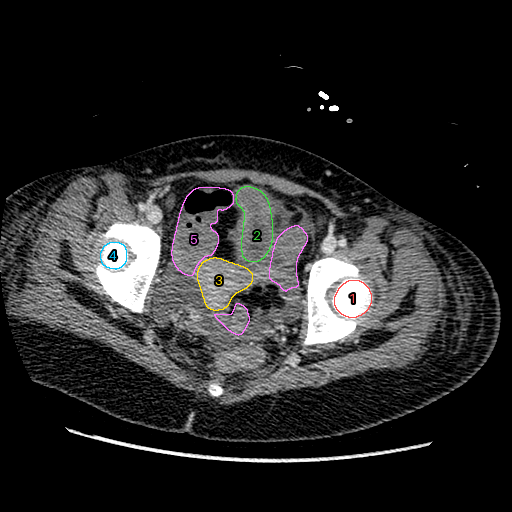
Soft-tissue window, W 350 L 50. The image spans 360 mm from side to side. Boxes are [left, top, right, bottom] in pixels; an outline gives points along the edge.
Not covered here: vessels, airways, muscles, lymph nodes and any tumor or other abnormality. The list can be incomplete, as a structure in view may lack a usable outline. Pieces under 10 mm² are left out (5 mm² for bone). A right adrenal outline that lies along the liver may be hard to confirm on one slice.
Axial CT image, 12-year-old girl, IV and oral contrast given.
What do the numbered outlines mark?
1: left femoral head
2: urinary bladder
3: uterus and cervix
4: right femoral head
5: large intestine
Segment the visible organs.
- Right femoral head: outline 109,242 119,242 123,244 126,249 126,261 121,267 116,269 106,267 102,264 100,259 100,252 103,246; about 3.1 cm² on this slice
- Gonads (ovaries): outline 169,268 172,269 176,276 178,292 171,315 166,323 161,327 157,324 153,314 153,294 156,284 166,270; outline 292,290 296,290 299,294 301,302 301,312 299,316 291,324 289,324 286,320 284,306; about 7.6 cm² on this slice
- Large intestine: outline 198,187 228,189 233,194 233,203 226,209 219,209 217,221 210,225 218,235 215,250 198,263 192,275 187,275 175,266 171,250 182,204 186,196; outline 236,303 243,305 247,309 249,316 249,321 245,329 241,334 238,335 228,330 214,315 230,314; outline 294,225 298,225 303,229 307,235 307,241 296,262 298,285 285,291 269,278 269,267 277,237 284,230; about 28.4 cm² on this slice
- Uterus and cervix: outline 213,257 243,266 252,273 251,283 246,288 237,292 226,307 218,310 213,310 206,306 197,280 197,271 201,263; about 10.2 cm² on this slice
- Rectum: outline 245,344 257,344 262,348 264,353 264,359 259,365 251,369 236,371 232,373 223,373 216,367 215,360 219,354 230,348; about 5.5 cm² on this slice
- Urinary bladder: outline 244,186 250,186 260,190 267,198 270,207 272,241 265,256 258,261 246,260 242,256 241,251 244,212 236,203 235,198 237,191; about 10.5 cm² on this slice
- Left femoral head: outline 348,280 359,280 363,282 369,288 371,293 371,303 368,309 364,313 356,317 348,317 341,314 334,305 334,296 338,288; about 5.7 cm² on this slice
- Other bones: outline 115,223 145,226 159,237 158,261 141,311 134,311 114,300 103,288 96,273 96,268 100,264 107,270 122,272 136,259 136,254 125,241 106,237 105,234; [210, 385, 221, 395]; outline 325,258 335,258 349,263 358,270 354,279 344,276 331,283 324,295 328,307 337,317 348,320 350,318 356,324 351,332 334,341 305,343 308,327 308,282 311,267
- Outer skin contour: outline 213,134 268,138 311,152 460,240 489,273 500,308 497,338 478,371 441,399 379,427 337,439 258,446 214,443 131,425 93,411 39,384 29,373 20,354 1,294 1,217 10,196 22,186 48,174 105,164 169,142